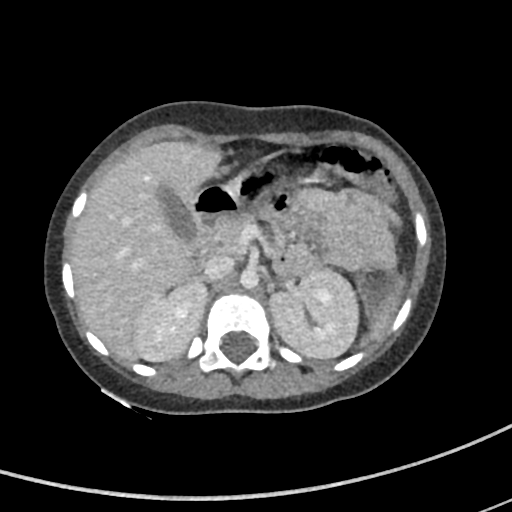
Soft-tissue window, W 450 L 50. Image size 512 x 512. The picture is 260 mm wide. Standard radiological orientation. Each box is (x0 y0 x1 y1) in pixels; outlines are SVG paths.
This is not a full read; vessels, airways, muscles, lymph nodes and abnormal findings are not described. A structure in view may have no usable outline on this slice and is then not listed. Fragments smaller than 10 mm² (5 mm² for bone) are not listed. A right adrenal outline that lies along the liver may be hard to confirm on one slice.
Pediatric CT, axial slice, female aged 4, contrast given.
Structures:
Spinal canal at (222 332 253 363). Liver: outline M168 142L195 144L216 151L220 158L215 171L195 190L189 206L166 181H159L155 187V200L169 232L179 242L188 244L186 279L143 304L131 329L132 347L137 356L136 360H131L112 350L82 320L71 267L72 242L86 204L100 181L136 152Z; about 45.0 cm² on this slice. The gallbladder is at outline M161 182L166 183L171 187L190 212L197 231V237L193 241L184 242L179 240L167 225L156 198L157 187Z; about 3.7 cm² on this slice. Spleen at outline M399 276H403L405 278L406 283L393 322L382 339L374 340L365 347L360 348L359 345L362 337L371 331L382 302Z; about 3.1 cm² on this slice. Stomach at outline M272 160L305 162L311 165L312 170L303 177L270 189L254 205L244 211L235 194L227 187L226 182L249 167Z; about 5.8 cm² on this slice. Pancreas at outline M242 213L251 215L256 220L257 227L251 225H242L238 229L237 238L239 245L244 252V256L241 260L237 261L229 255L218 254L219 242L217 220L218 218L224 215H239Z; about 3.0 cm² on this slice. Duodenum at outline M209 185L225 187L235 197L240 207V212L237 214H222L216 220L217 252L205 263L203 269V273L209 280L189 281L187 278V254L199 236L198 227L192 213V204L198 193Z; (273 254 295 276); about 7.9 cm² on this slice. Small intestine at outline M304 188L332 193L351 188L391 207L402 222L395 268L350 270L332 266L294 278L298 264L296 258L288 253H276L275 247L303 242L308 252L320 260L327 251L326 238L313 227H279L258 218L251 209L271 191Z; about 22.6 cm² on this slice. Large intestine at outline M325 144H341L360 148L374 154L383 161L395 183L397 194L395 204L392 205L315 166L310 161V154L318 146Z; outline M366 271H396L398 273L381 300L369 329L362 301L352 279V275L354 273Z; about 11.0 cm² on this slice. Right kidney: outline M196 282L205 286L206 303L199 328L188 347L179 355L166 360L152 361L141 357L134 345L133 332L138 315L144 306L162 294H169L180 286Z; about 10.7 cm² on this slice. Left kidney: outline M322 269L337 272L348 281L357 301L358 320L353 340L343 353L331 358L315 359L295 350L278 333L272 319L270 296L276 292H292L304 276Z; about 15.5 cm² on this slice. The skeleton is at (62 264 74 296); (73 193 86 216); (86 332 107 354); (133 364 155 375); outline M231 294L247 296L255 300L263 309L269 328L267 336L269 361L268 365L260 370L250 368L238 370L228 366L205 371L200 367V359L206 353L203 346L197 355L188 356L195 337H198L203 345L208 337V317L214 303L221 297Z with a hole M241 329L255 337L259 347L245 361L236 366L221 352L218 345L221 336L226 332Z; (280 348 300 362); (335 353 362 370); (393 300 410 329); (416 214 426 244). Outer skin contour at outline M179 101L248 106L314 105L340 110L382 128L416 162L435 194L443 218V287L425 337L405 364L383 383L361 395L305 411L179 415L138 409L116 401L101 390L73 359L60 337L44 287V249L53 210L73 173L107 135L141 112Z.